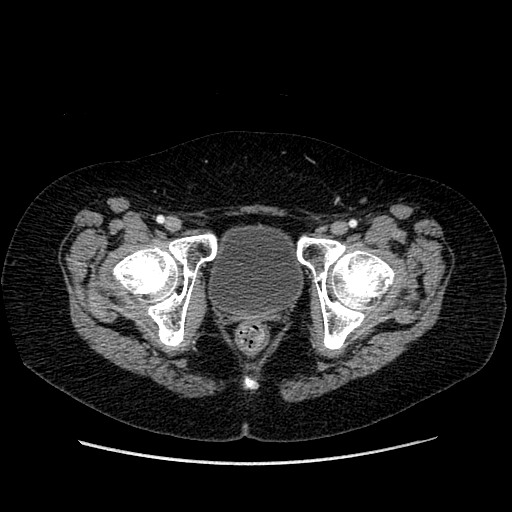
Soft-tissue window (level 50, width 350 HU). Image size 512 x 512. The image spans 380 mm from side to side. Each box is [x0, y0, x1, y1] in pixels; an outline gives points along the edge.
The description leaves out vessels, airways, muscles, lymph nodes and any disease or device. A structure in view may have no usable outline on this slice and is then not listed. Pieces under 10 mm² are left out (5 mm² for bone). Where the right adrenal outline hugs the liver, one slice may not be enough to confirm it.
Axial CT image, girl, 13 years old, IV and oral contrast given.
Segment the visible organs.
| Organ or tissue | Where |
|---|---|
| Head of the right femur | outline 149,248 166,252 173,259 177,268 177,282 174,289 166,297 156,302 138,299 115,278 113,273 114,267 124,258 |
| Bladder | outline 248,226 274,228 291,242 301,274 301,289 294,303 285,311 234,313 219,308 210,297 210,276 223,237 230,230 |
| Rectum | outline 248,320 255,320 264,323 268,327 270,333 267,346 259,354 255,356 248,356 240,351 236,345 234,338 237,327 242,322 |
| Head of the left femur | outline 357,251 367,252 379,258 391,268 394,274 394,280 389,290 383,295 378,304 369,310 356,310 344,305 337,298 332,286 332,271 337,261 344,255 |
| Remaining bones | outline 204,234 210,234 215,238 216,253 212,259 199,264 196,280 192,285 185,311 182,340 176,345 167,345 160,339 159,326 148,313 148,309 172,292 179,295 183,289 184,265 170,251 169,245 175,240; [246, 379, 253, 386]; outline 303,237 332,240 345,247 333,266 331,277 325,281 325,289 332,302 338,300 344,306 359,311 363,318 359,325 347,334 342,344 335,349 331,349 324,344 324,320 318,289 314,285 314,273 309,266 300,262 297,257 298,242 |
| Body surface (skin) | outline 232,131 279,132 322,140 391,170 445,184 469,200 495,236 508,282 503,318 485,364 469,377 391,417 346,433 289,443 255,439 194,441 152,433 85,405 34,373 20,354 1,292 1,265 14,231 31,202 52,182 74,170 102,162 133,160 202,136 |